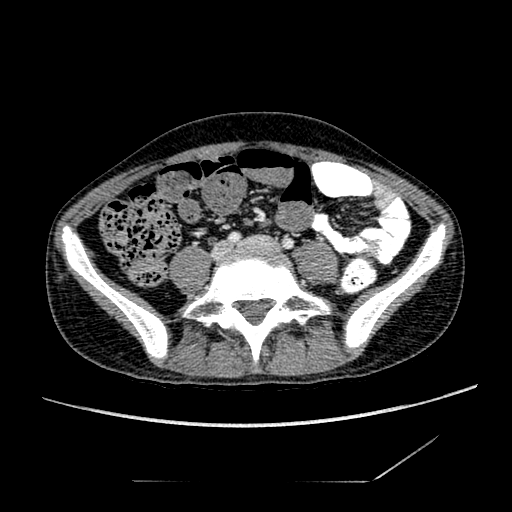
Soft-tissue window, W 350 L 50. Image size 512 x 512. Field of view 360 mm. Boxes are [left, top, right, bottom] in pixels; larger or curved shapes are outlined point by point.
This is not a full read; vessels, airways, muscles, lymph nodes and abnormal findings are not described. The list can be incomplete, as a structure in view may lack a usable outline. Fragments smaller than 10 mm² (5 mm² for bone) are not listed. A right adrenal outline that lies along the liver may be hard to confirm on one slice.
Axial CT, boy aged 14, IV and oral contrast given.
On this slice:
[{"structure": "small bowel", "location": ["outline 254,145 275,148 311,162 343,162 393,189 403,200 411,219 409,233 394,258 384,264 362,253 341,254 313,229 296,233 283,230 274,220 281,192 274,185 248,179 242,202 224,216 216,215 196,188 189,196 197,201 201,214 192,225 180,217 177,205 166,200 157,183 160,168 168,164 220,156"], "area": "area 78.8 cm²"},
{"structure": "large bowel", "location": ["outline 145,182 152,182 157,187 176,216 181,232 180,245 163,260 167,265 166,278 154,287 139,287 127,279 118,266 118,257 106,248 98,230 98,215 103,204 111,198 125,200 130,187", "[337, 255, 377, 295]"], "area": "area 36.0 cm²"},
{"structure": "bone", "location": ["outline 66,226 79,240 91,266 99,277 119,294 159,319 166,333 167,347 164,355 161,357 152,355 147,350 135,326 121,309 71,266 66,255 66,245 62,239 63,229", "outline 247,259 257,259 273,268 283,266 303,292 320,299 328,308 328,313 324,309 304,323 294,318 287,322 279,321 263,339 256,360 245,336 235,326 224,328 216,321 207,325 205,321 183,314 188,304 208,291 221,266 with a hole 266,297 276,303 259,325 248,323 231,306 237,299", "outline 440,225 444,226 445,232 441,241 441,251 437,263 425,271 388,304 375,321 364,341 357,346 349,346 346,342 346,328 354,312 371,297 395,283 409,270 419,257 432,233"]},
{"structure": "body surface (skin)", "location": ["outline 234,112 287,112 331,124 421,181 445,201 461,232 463,286 453,318 430,347 402,363 362,377 305,385 188,387 118,375 86,360 66,342 52,316 46,291 46,248 52,223 60,209 90,182 161,134 194,120"]}]